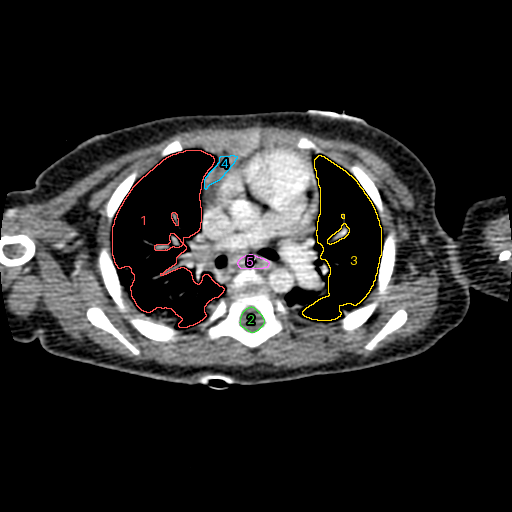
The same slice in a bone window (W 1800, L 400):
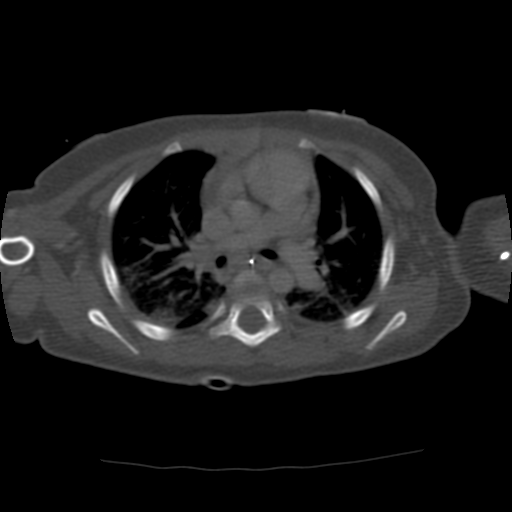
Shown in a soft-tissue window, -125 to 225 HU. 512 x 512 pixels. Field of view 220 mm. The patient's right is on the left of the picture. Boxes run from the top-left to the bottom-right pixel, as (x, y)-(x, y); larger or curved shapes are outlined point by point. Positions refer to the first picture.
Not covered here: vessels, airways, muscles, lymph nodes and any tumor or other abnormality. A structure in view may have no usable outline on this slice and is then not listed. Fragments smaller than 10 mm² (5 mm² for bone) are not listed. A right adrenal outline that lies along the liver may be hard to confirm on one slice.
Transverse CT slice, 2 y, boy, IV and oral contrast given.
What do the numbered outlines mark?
1: right lung
2: spinal canal
3: left lung
4: thymus
5: esophagus
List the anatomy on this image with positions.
- Right lung: outline (185, 150) (201, 150) (213, 156) (214, 162) (201, 183) (200, 228) (183, 238) (186, 249) (163, 273) (184, 267) (191, 272) (196, 283) (208, 274) (224, 290) (206, 304) (206, 316) (202, 320) (179, 327) (182, 319) (170, 308) (157, 307) (146, 312) (136, 305) (130, 290) (134, 279) (131, 269) (128, 266) (118, 268) (114, 262) (112, 226) (132, 187) (163, 159) with a hole (171, 233) (182, 244) (156, 250) (155, 245) (170, 242)
- Thymus: (204, 155)-(237, 189)
- Esophagus: (237, 254)-(269, 268)
- Spinal canal: (239, 306)-(264, 332)
- Left lung: outline (318, 155) (357, 181) (371, 201) (381, 227) (381, 255) (373, 285) (356, 305) (340, 305) (340, 316) (331, 320) (311, 319) (302, 314) (306, 307) (329, 294) (330, 268) (320, 258) (323, 248) (316, 235) (320, 188) (314, 159) with a hole (344, 223) (348, 233) (328, 243) (327, 240)
- Skeleton: (0, 235)-(34, 266); outline (93, 307) (96, 307) (102, 311) (109, 322) (138, 351) (138, 353) (135, 354) (113, 334) (94, 325) (88, 319) (87, 312) (90, 308); outline (104, 251) (111, 261) (117, 276) (120, 290) (119, 297) (123, 305) (122, 308) (114, 300) (104, 282) (100, 267) (100, 256); (107, 174)-(135, 216); outline (135, 319) (149, 321) (155, 324) (165, 326) (169, 328) (173, 332) (173, 334) (170, 339) (165, 341) (154, 340) (144, 335) (134, 325) (132, 320); (163, 141)-(181, 154); outline (258, 295) (266, 296) (271, 303) (274, 317) (281, 326) (277, 333) (256, 346) (246, 345) (230, 335) (221, 335) (217, 337) (212, 337) (210, 335) (210, 329) (217, 326) (228, 316) (230, 307) (233, 303) (240, 298) with a hole (248, 304) (254, 305) (261, 312) (266, 321) (265, 325) (254, 333) (245, 331) (238, 324) (239, 315) (243, 308); (211, 302)-(225, 319); (235, 270)-(261, 285); (278, 304)-(283, 310); (298, 138)-(313, 147); (343, 304)-(375, 330); outline (354, 167) (359, 168) (372, 181) (379, 195) (381, 209) (374, 202) (354, 174) (352, 169); outline (402, 309) (406, 313) (406, 320) (398, 328) (386, 334) (371, 349) (368, 349) (366, 346) (385, 326) (394, 314); (379, 237)-(394, 293)
- Outer skin contour: outline (290, 110) (322, 110) (350, 115) (401, 142) (428, 171) (437, 210) (448, 224) (457, 223) (480, 201) (492, 199) (504, 204) (510, 210) (510, 292) (475, 300) (447, 334) (411, 357) (360, 370) (264, 384) (184, 384) (151, 379) (67, 359) (16, 334) (1, 304) (0, 274) (1, 208) (15, 193) (80, 143) (113, 130) (173, 116)